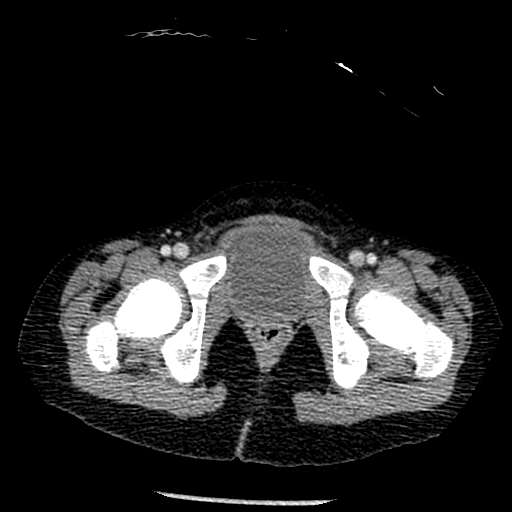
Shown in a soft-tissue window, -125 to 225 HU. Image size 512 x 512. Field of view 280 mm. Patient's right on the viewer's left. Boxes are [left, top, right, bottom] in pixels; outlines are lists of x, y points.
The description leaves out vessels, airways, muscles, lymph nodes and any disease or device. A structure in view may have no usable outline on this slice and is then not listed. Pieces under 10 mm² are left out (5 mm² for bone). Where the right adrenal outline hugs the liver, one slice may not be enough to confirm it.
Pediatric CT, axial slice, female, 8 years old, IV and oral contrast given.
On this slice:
[{"structure": "right femoral head", "location": ["outline 151,279 163,280 179,293 183,303 179,322 172,330 162,335 120,337 116,344 119,366 117,371 106,372 97,369 87,353 90,329 112,320 131,290"]},
{"structure": "urinary bladder", "location": ["outline 253,225 293,228 305,232 314,241 315,248 305,265 309,306 299,319 284,323 251,321 237,315 232,308 229,297 232,256 220,242 231,231"]},
{"structure": "rectum", "location": ["outline 267,324 279,324 284,326 289,333 285,347 277,355 271,356 259,353 255,350 251,341 251,334 253,330 259,326"]},
{"structure": "left proximal femur", "location": ["outline 373,290 394,296 423,322 432,323 449,338 451,354 439,373 432,377 417,375 416,359 411,353 380,341 359,324 357,310 360,300"]},
{"structure": "other bones", "location": ["outline 192,298 206,300 204,305 205,317 201,338 199,367 197,375 192,380 180,382 171,374 161,348 168,338 175,335 183,325 191,319 193,311", "outline 217,256 223,256 225,258 226,268 223,275 210,287 205,297 199,293 190,294 186,286 187,285 180,276 180,272 196,262", "outline 314,256 339,266 350,275 352,280 347,293 342,296 347,301 344,316 354,332 364,341 368,355 365,371 351,387 341,386 334,379 329,319 331,301 340,298 338,296 331,297 331,294 312,275 309,267 310,259"]},
{"structure": "outer skin contour", "location": ["outline 256,181 290,182 313,189 362,225 447,254 469,267 483,282 498,313 497,338 471,393 436,435 420,443 338,465 274,467 240,461 204,461 157,452 117,439 57,409 43,397 24,363 19,337 32,298 52,267 85,244 170,222 224,189"]}]